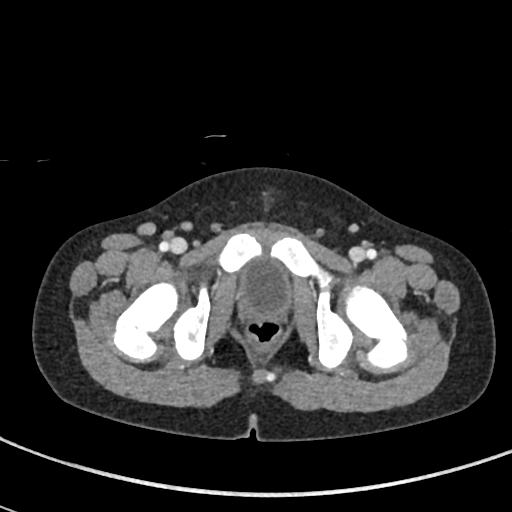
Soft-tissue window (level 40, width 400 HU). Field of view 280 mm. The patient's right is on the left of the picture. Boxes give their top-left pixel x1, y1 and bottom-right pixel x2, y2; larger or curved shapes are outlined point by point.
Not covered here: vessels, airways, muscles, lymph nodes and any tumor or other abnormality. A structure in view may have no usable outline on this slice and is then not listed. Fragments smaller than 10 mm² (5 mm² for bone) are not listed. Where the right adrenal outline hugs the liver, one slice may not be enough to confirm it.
Pediatric CT, axial slice, 6 y, male, contrast given.
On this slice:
The right proximal femur is at outline [159, 283, 173, 285, 177, 294, 176, 306, 172, 313, 154, 331, 147, 333, 155, 344, 154, 352, 144, 358, 132, 356, 116, 344, 114, 334, 118, 319, 141, 294]. The urinary bladder is at x1=241 y1=256 x2=288 y2=314. The rectum is at x1=245 y1=319 x2=281 y2=353. Left proximal femur at outline [361, 288, 368, 288, 377, 293, 403, 327, 406, 335, 406, 355, 399, 363, 390, 366, 378, 366, 372, 364, 369, 360, 368, 354, 381, 340, 367, 335, 351, 321, 347, 312, 349, 298]. The other bones are at x1=174 y1=288 x2=210 y2=359; x1=220 y1=234 x2=261 y2=272; outline [284, 238, 292, 238, 302, 244, 319, 270, 330, 279, 326, 285, 322, 287, 320, 279, 314, 274, 300, 276, 294, 273, 282, 260, 271, 254, 273, 245]; x1=317 y1=291 x2=352 y2=367. Skin surface at outline [254, 167, 285, 168, 328, 180, 386, 216, 447, 242, 467, 257, 485, 286, 495, 330, 491, 376, 472, 404, 451, 415, 392, 431, 319, 441, 270, 442, 202, 439, 125, 425, 78, 409, 54, 393, 36, 362, 32, 319, 40, 283, 59, 247, 88, 226, 145, 209, 200, 178].